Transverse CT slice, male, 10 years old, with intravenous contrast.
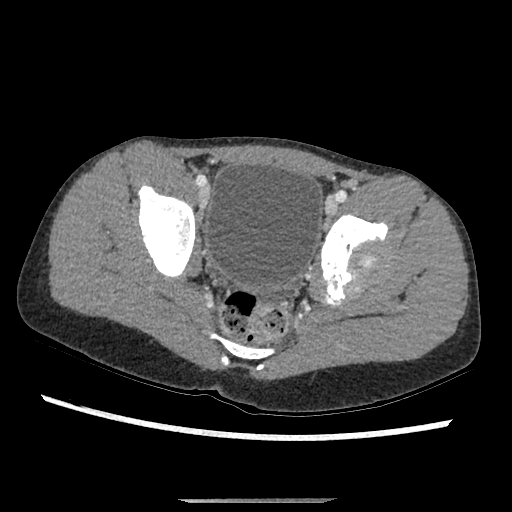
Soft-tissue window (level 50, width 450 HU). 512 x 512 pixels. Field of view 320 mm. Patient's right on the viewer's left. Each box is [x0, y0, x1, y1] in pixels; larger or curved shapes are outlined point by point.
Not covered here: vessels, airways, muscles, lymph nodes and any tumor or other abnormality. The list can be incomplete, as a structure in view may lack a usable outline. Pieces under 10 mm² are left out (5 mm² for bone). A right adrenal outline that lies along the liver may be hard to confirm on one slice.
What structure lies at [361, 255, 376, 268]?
Left femoral head.
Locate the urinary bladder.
Outline 235,162 266,162 293,168 313,177 322,188 321,228 315,254 304,272 283,288 259,290 238,285 222,275 207,256 204,224 214,179 222,167; about 49.9 cm² on this slice.
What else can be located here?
- Rectum: outline 231,287 277,296 284,304 291,320 286,336 272,345 251,346 221,333 217,321 218,308 224,293; about 13.7 cm² on this slice
- Other bones: outline 143,185 149,186 159,195 173,197 186,203 193,213 195,229 192,251 185,267 176,276 167,276 159,271 145,246 139,224 138,192; outline 212,334 215,334 221,338 242,346 259,349 271,349 273,350 273,352 264,357 259,358 241,357 233,354 219,339 211,337; [222, 358, 227, 363]; [258, 365, 263, 368]; outline 348,214 371,223 382,222 387,226 387,232 383,239 377,236 373,240 368,239 351,250 346,270 352,278 342,286 344,297 338,303 332,304 326,300 326,296 329,296 327,292 328,282 323,276 321,251 331,227 343,215
- Outer skin contour: outline 143,136 282,138 396,168 420,180 451,207 469,238 477,275 481,324 480,341 473,359 447,377 378,403 333,411 281,413 242,405 209,391 177,389 135,377 94,361 33,330 18,308 17,284 46,210 67,179 85,162 113,146